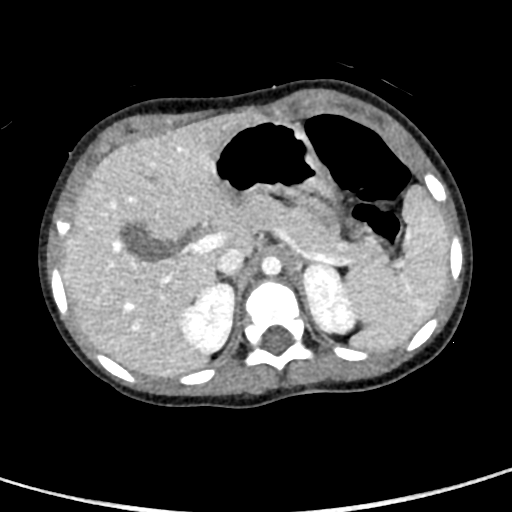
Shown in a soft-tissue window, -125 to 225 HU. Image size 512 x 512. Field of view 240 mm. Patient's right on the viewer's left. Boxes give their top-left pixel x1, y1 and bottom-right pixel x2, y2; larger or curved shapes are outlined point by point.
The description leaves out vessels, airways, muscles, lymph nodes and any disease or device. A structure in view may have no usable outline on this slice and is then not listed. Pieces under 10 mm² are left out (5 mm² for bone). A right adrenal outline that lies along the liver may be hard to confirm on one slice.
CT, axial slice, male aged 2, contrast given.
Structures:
Liver: outline [227, 113, 265, 116, 249, 119, 231, 129, 207, 162, 212, 183, 228, 197, 252, 236, 253, 250, 248, 255, 235, 247, 225, 249, 215, 261, 216, 281, 205, 284, 177, 315, 175, 326, 180, 338, 194, 352, 208, 357, 209, 361, 201, 367, 172, 376, 133, 371, 100, 350, 84, 333, 74, 315, 66, 284, 64, 252, 76, 203, 96, 166, 116, 148, 133, 140, 163, 134] with a hole [125, 217, 142, 217, 157, 237, 181, 239, 185, 244, 183, 250, 176, 257, 156, 264, 144, 263, 125, 253, 116, 233, 117, 224]; 65.5 cm²
Gallbladder: x1=117 y1=218 x2=184 y2=263; 4.1 cm²
Right kidney: outline [218, 283, 227, 283, 234, 290, 232, 326, 224, 345, 217, 351, 204, 355, 184, 341, 179, 333, 177, 320, 183, 309, 206, 286, 213, 286]; 6.7 cm²
Stomach: outline [264, 118, 283, 120, 300, 132, 338, 198, 340, 211, 337, 215, 328, 215, 289, 197, 267, 192, 236, 199, 215, 185, 210, 175, 209, 160, 217, 146, 239, 125]; 17.4 cm²
Pancreas: outline [256, 194, 271, 196, 283, 206, 313, 218, 329, 233, 336, 246, 343, 252, 346, 252, 354, 242, 364, 242, 378, 249, 381, 254, 363, 265, 352, 267, 353, 263, 349, 259, 301, 249, 280, 228, 266, 229, 254, 234, 241, 220, 238, 209]; 8.1 cm²
Spinal canal: x1=262 y1=327 x2=291 y2=355
Large intestine: outline [320, 110, 346, 112, 371, 125, 410, 169, 411, 181, 395, 205, 401, 231, 393, 246, 364, 235, 354, 227, 349, 210, 353, 202, 325, 176, 316, 161, 300, 130, 300, 121]; 18.8 cm²
Left kidney: outline [312, 265, 327, 266, 339, 275, 356, 318, 356, 324, 349, 332, 332, 334, 322, 329, 315, 322, 310, 311, 304, 284, 304, 272]; 5.8 cm²
Spleen: outline [414, 185, 429, 194, 446, 230, 449, 251, 445, 289, 432, 314, 401, 344, 384, 351, 357, 349, 349, 340, 364, 323, 356, 315, 345, 276, 349, 271, 360, 268, 381, 266, 399, 272, 403, 269, 406, 261, 403, 239, 407, 225, 403, 207, 406, 195]; 21.0 cm²
Bones: x1=52 y1=270 x2=66 y2=312; x1=57 y1=221 x2=69 y2=234; x1=98 y1=355 x2=133 y2=381; x1=181 y1=370 x2=213 y2=384; outline [266, 282, 281, 284, 293, 293, 298, 309, 298, 314, 294, 319, 300, 319, 303, 323, 299, 343, 310, 352, 309, 357, 291, 359, 280, 369, 268, 363, 248, 364, 246, 361, 256, 349, 280, 356, 297, 342, 287, 328, 277, 323, 268, 326, 255, 343, 248, 339, 245, 330, 254, 323, 246, 309, 246, 302, 251, 293]; x1=335 y1=347 x2=366 y2=360; x1=408 y1=320 x2=436 y2=349; x1=425 y1=175 x2=445 y2=200; x1=450 y1=238 x2=461 y2=278
Skin surface: outline [308, 78, 335, 78, 380, 96, 425, 135, 447, 165, 465, 206, 473, 250, 469, 293, 451, 338, 418, 369, 396, 381, 365, 391, 317, 392, 239, 409, 222, 406, 168, 407, 121, 393, 97, 377, 66, 344, 48, 310, 40, 285, 40, 224, 50, 193, 70, 152, 103, 118, 137, 102, 170, 96, 226, 96]